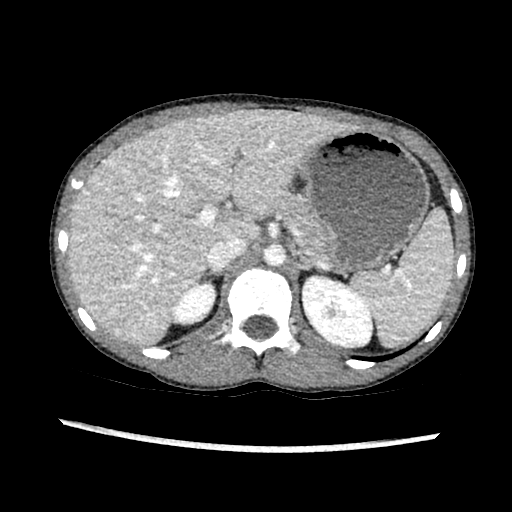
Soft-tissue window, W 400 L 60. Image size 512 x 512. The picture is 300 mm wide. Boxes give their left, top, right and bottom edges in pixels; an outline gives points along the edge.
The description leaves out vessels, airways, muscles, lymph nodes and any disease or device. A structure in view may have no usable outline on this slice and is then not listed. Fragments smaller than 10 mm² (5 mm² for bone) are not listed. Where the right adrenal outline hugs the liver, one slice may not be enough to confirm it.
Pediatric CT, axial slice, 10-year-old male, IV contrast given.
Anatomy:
- Liver: outline (246, 109) (288, 110) (357, 127) (327, 135) (300, 154) (287, 187) (271, 202) (269, 214) (255, 221) (260, 231) (254, 239) (246, 242) (239, 238) (226, 238) (209, 249) (205, 271) (175, 300) (167, 329) (157, 342) (137, 344) (113, 335) (83, 304) (70, 268) (71, 219) (87, 180) (107, 156) (143, 134) (178, 122)
- Right kidney: left=172, top=284, right=215, bottom=324
- Right adrenal gland: left=204, top=271, right=224, bottom=277
- Spinal canal: left=243, top=314, right=276, bottom=340
- Pancreas: outline (283, 193) (292, 193) (305, 200) (313, 218) (327, 233) (331, 263) (312, 258) (298, 243) (301, 232) (272, 206) (275, 200)
- Stomach: outline (352, 130) (379, 133) (405, 149) (427, 180) (429, 201) (417, 227) (393, 254) (373, 266) (346, 270) (332, 259) (330, 235) (312, 213) (298, 165) (302, 155) (315, 143)
- Left adrenal gland: left=300, top=257, right=323, bottom=270
- Left kidney: outline (312, 275) (325, 276) (347, 286) (366, 306) (371, 317) (372, 330) (369, 340) (364, 345) (340, 346) (327, 340) (313, 328) (305, 313) (302, 297) (303, 285)
- Spleen: outline (435, 206) (445, 211) (452, 242) (452, 270) (446, 291) (436, 311) (420, 330) (403, 343) (385, 346) (380, 341) (370, 309) (350, 285) (350, 280) (355, 274) (369, 270) (401, 276) (403, 273) (398, 261)
- Skeleton: left=57, top=230, right=68, bottom=251; left=71, top=179, right=83, bottom=188; left=78, top=308, right=95, bottom=330; left=142, top=348, right=169, bottom=358; outline (253, 268) (277, 273) (287, 283) (291, 293) (288, 327) (292, 338) (299, 346) (294, 353) (288, 347) (272, 346) (258, 354) (250, 347) (235, 348) (230, 341) (221, 341) (231, 332) (232, 327) (232, 314) (228, 302) (229, 291) (247, 270) with a hole (255, 313) (270, 315) (279, 326) (279, 329) (264, 341) (253, 340) (239, 329) (241, 322); left=346, top=359, right=373, bottom=369; left=425, top=322, right=441, bottom=341; left=450, top=189, right=462, bottom=212; left=457, top=254, right=466, bottom=276
- Outer skin contour: outline (229, 93) (326, 100) (386, 114) (424, 133) (452, 165) (471, 206) (475, 235) (473, 276) (454, 324) (441, 342) (417, 363) (383, 383) (356, 391) (301, 393) (260, 383) (220, 391) (196, 391) (168, 385) (115, 361) (97, 349) (75, 325) (54, 284) (49, 248) (52, 211) (67, 171) (85, 148) (132, 114) (181, 98)